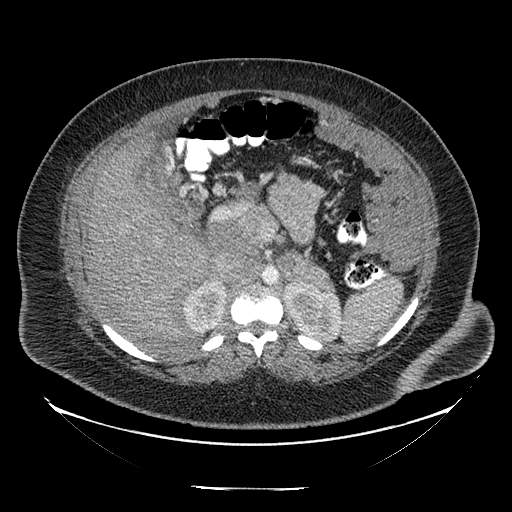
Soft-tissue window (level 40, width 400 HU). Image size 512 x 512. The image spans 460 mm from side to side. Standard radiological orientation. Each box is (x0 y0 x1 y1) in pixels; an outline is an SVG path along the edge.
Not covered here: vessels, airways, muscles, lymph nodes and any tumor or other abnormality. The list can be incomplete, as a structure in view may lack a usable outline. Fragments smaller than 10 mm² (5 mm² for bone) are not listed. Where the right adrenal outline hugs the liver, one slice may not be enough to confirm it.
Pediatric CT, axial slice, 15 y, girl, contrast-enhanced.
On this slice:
[{"structure": "liver", "location": ["outline M148 132L155 136L156 150L149 168L135 173L137 186L211 255L224 261L219 271L201 275L187 285L178 298L179 320L192 339L157 335L127 318L105 293L90 254L88 210L99 172L115 151Z"]},
{"structure": "large intestine", "location": ["outline M248 98L268 102L287 99L300 102L313 117V135L298 136L281 143L264 141L257 147L247 143L241 147L233 145L227 152L212 158L203 181L189 177L184 164L175 155L177 129L198 118L213 116L231 103L241 104Z", "(336 208 368 249)", "(344 255 390 288)"]},
{"structure": "right kidney", "location": ["(182 276 225 332)"]},
{"structure": "duodenum", "location": ["outline M233 190L248 199L259 196L255 203L246 208L237 217L241 234L260 252L261 259L259 261L237 254H215L208 246L206 227L209 214L220 202L234 198Z"]},
{"structure": "stomach", "location": ["(236 181 258 197)"]},
{"structure": "pancreas", "location": ["outline M257 203H262L265 205L277 220L278 228L275 229L270 226H262L259 229L258 241L256 243H253L245 236L240 225V217L243 213Z", "outline M291 249L295 250L321 267L329 276L333 284L334 290L326 291L310 282L303 280L286 279L283 274H287L291 270L295 259Z"]},
{"structure": "spinal canal", "location": ["(250 320 266 336)"]},
{"structure": "small intestine", "location": ["outline M281 171L293 172L303 179L312 180L330 189V192L320 201L315 220L316 236L309 245H302L294 240L266 202L267 188L274 180V174Z"]},
{"structure": "left kidney", "location": ["outline M293 281L310 284L327 294L332 293L337 297L341 323L338 334L333 341H317L305 335L298 328L283 297L285 286Z"]},
{"structure": "spleen", "location": ["outline M387 277L397 278L403 285L402 300L395 314L382 332L369 344L363 346L347 345L341 338V329L343 312L348 299L353 294H357Z"]},
{"structure": "bones", "location": ["outline M105 325L109 326L120 336L135 346L138 350L152 358L153 361L142 359L132 355L121 348L111 339L105 331Z", "(202 335 223 350)", "(231 294 282 325)", "outline M243 331L251 333L256 338H259L266 331H275L277 337L273 341L267 340L263 345L262 352L258 356L251 343L241 341L238 338L239 333Z", "outline M300 335L306 336L318 342L322 346L317 350L309 349L301 344L298 340V336Z", "outline M415 299H417V305L409 319L392 337L384 343L379 344L380 340Z"]},
{"structure": "skin surface", "location": ["outline M212 58H290L342 68L384 86L428 121L464 174L478 214L480 233L473 289L492 318L494 343L488 359L477 371L430 389L414 391L388 407L341 423L302 429L238 430L194 427L133 413L42 368L27 355L19 339L21 279L17 261V226L29 185L48 149L82 108L111 88L158 68Z"]}]